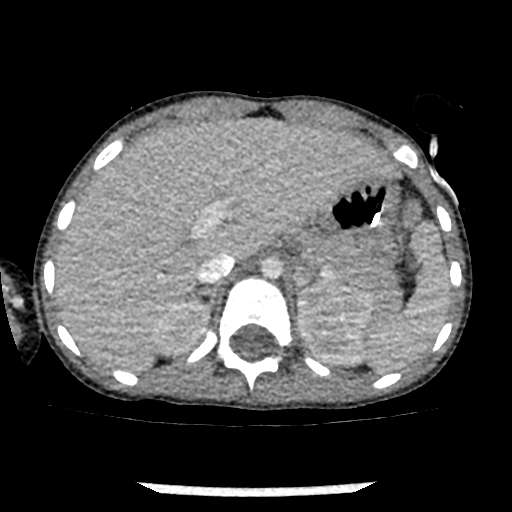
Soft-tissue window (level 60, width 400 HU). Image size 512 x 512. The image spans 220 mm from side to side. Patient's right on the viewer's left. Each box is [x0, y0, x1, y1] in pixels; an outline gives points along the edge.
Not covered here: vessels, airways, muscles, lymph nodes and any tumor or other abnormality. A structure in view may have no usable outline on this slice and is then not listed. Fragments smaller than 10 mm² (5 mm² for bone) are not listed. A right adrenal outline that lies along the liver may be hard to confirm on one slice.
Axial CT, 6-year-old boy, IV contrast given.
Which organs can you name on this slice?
Liver, right kidney, right adrenal, vertebral canal, left adrenal, left kidney, pancreas, stomach, small bowel, spleen and large bowel.
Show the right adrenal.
At [196, 286, 216, 308].
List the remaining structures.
Liver: outline 238,119 276,120 353,136 378,150 402,175 373,176 342,188 327,198 310,217 253,253 236,256 220,250 205,257 199,266 195,285 155,324 150,337 154,360 149,366 122,368 92,357 64,324 56,285 62,242 81,199 118,157 146,136 184,125
Right kidney: outline 189,301 200,302 208,308 209,320 205,331 193,345 177,355 168,356 159,353 152,346 152,337 158,323 174,306
Vertebral canal: outline 248,324 256,324 264,327 269,331 273,338 273,347 271,351 266,356 255,361 245,360 238,356 233,351 230,343 233,333 240,327
Left adrenal: [292, 271, 313, 291]
Left kidney: outline 320,284 350,287 366,293 371,299 371,313 362,336 363,359 355,365 335,366 326,363 314,355 302,341 297,323 298,296 304,288
Pancreas: outline 302,231 316,232 347,243 364,260 391,269 397,277 402,293 402,303 397,312 389,320 367,329 373,313 371,295 364,289 340,284 330,267 313,258 302,246 298,239
Stomach: outline 373,178 391,180 399,192 400,208 396,217 388,225 375,231 349,234 335,233 322,226 319,213 329,199 359,182
Small bowel: outline 385,230 388,230 392,233 398,249 397,260 393,265 384,265 365,259 351,243 342,239 342,237 344,236 362,235
Spleen: outline 428,220 439,232 448,270 449,297 443,321 433,342 419,356 393,371 376,373 366,362 366,333 393,319 416,290 415,275 420,266 410,239 415,226
Large bowel: outline 406,198 416,198 420,201 422,207 421,216 410,231 406,230 403,227 402,219 402,205 403,201; [405, 246, 416, 272]
Bone: [44, 261, 54, 292]; [57, 201, 74, 229]; [58, 326, 79, 355]; [94, 140, 121, 169]; [113, 370, 137, 385]; [188, 331, 216, 362]; outline 250,278 264,280 279,291 285,302 291,338 287,344 281,345 266,327 257,323 241,325 229,337 230,349 246,362 255,363 268,357 279,359 277,369 260,372 251,388 245,375 237,368 227,367 218,352 220,320 230,291 237,283; [306, 358, 329, 376]; [374, 373, 400, 388]; [394, 145, 417, 167]; [433, 323, 451, 350]; [437, 206, 451, 231]; [449, 262, 461, 285]
Body surface (skin): outline 199,90 257,97 304,94 339,100 384,118 424,148 431,172 459,208 471,258 471,303 467,320 453,352 428,381 398,397 355,409 251,411 155,400 126,401 85,385 52,354 45,351 31,353 19,345 1,308 4,304 1,261 24,264 31,259 50,209 66,179 88,149 115,122 155,100